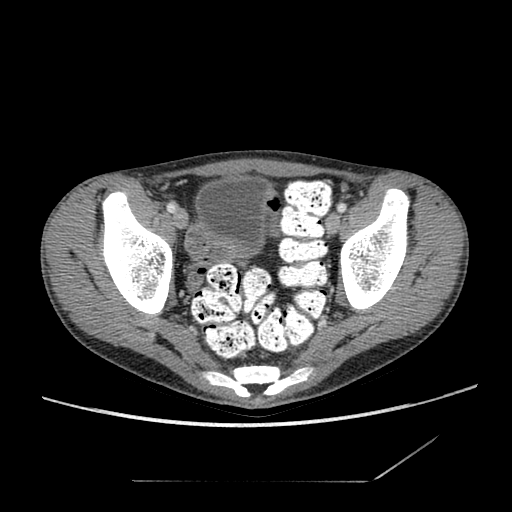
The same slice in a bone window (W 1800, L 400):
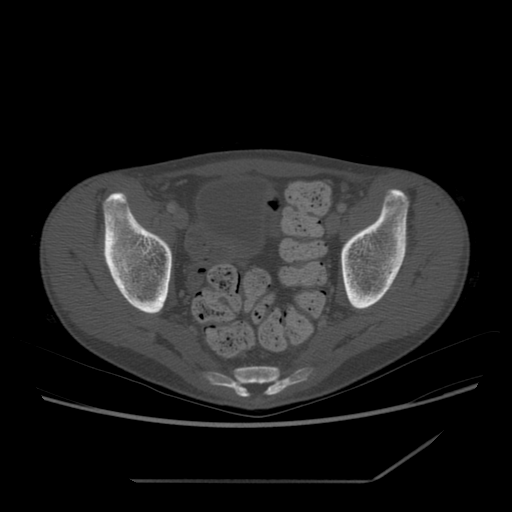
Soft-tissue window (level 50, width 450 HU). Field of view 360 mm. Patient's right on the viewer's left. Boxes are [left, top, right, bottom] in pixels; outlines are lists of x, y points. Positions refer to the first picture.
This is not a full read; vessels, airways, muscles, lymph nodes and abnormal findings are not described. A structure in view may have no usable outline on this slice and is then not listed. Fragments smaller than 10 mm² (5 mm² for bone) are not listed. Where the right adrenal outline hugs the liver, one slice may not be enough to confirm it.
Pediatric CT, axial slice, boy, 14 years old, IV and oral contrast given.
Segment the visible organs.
- Small intestine: outline 194,220 197,220 202,231 214,243 237,256 248,258 249,263 246,268 239,267 231,262 216,262 208,264 205,267 202,281 190,293 186,288 187,269 190,257 184,248 184,237 189,225; [265, 188, 282, 237]
- Large intestine: outline 299,179 325,179 334,185 333,199 324,218 328,242 328,297 318,325 306,341 286,351 252,348 230,358 221,358 207,344 192,313 193,293 204,284 209,266 227,263 242,271 253,266 262,268 271,277 276,302 284,305 291,300 296,290 283,286 278,277 282,264 279,245 283,237 280,219 285,204 284,188 289,182
- Urinary bladder: outline 231,176 261,177 271,184 263,207 263,243 261,248 251,255 236,253 215,241 205,231 197,214 196,198 200,190 210,182
- Skeleton: outline 118,191 125,194 136,220 165,241 171,250 168,293 163,307 155,314 142,312 126,300 114,283 104,260 103,203 110,194; outline 249,366 276,367 279,370 277,378 279,380 291,376 298,368 301,367 306,367 311,371 307,378 303,381 289,385 281,391 271,395 264,392 274,383 273,381 263,383 242,383 240,385 249,393 246,397 238,395 230,387 212,384 205,376 209,372 217,372 236,381 234,370 236,368; outline 393,188 401,190 408,201 404,259 384,295 369,307 358,309 349,302 345,293 341,274 341,250 351,236 376,220 386,192
- Outer skin contour: outline 232,150 286,150 395,168 422,176 440,187 463,218 469,246 461,291 443,322 404,356 371,375 325,395 259,413 208,403 156,385 119,368 81,344 58,317 42,278 42,232 57,203 79,183 100,174